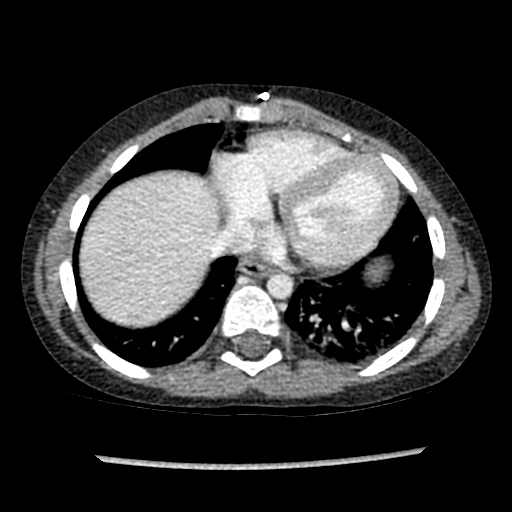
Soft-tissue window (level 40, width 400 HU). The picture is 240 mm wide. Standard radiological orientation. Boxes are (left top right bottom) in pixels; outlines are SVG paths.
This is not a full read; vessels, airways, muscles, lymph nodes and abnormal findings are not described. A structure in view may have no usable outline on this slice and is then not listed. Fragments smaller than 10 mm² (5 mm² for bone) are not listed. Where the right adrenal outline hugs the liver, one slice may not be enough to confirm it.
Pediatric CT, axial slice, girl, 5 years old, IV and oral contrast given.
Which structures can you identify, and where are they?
- Spinal canal: outline M249 330H254L262 335L265 341L263 353L254 358L242 357L237 351L238 338L243 333Z
- Right lung: outline M203 124H219L222 126L219 136L209 150L204 169L200 171L191 167H157L132 175L107 188V184L144 149L161 138Z; outline M143 335L150 338L149 346L150 351L153 353L152 355L146 353L140 357L130 360L118 353L116 349L117 344L125 346Z; outline M222 258H232L235 264L231 274L233 282L224 293L217 320L198 345L180 349V343L186 336L182 332H163L168 326L183 316L188 306L192 303L201 302L209 304L217 298L213 294L207 297L205 296L202 299L200 296L210 286L217 263Z
- Left lung: outline M409 200L425 223L431 247V283L423 305L404 335L373 355L355 363L338 362L320 355L302 343L284 322L283 314L289 298L305 279L333 276L350 269L354 270L357 284L364 291L370 294L383 292L400 266L396 252L379 246Z
- Heart: outline M265 129L316 132L373 156L390 169L398 187L397 207L384 235L371 250L329 273L298 275L225 248L222 201L214 180L212 156L236 138Z
- Esophagus: outline M247 259H255L268 264L270 267L268 275L264 278H254L241 273L238 270L237 266L240 262Z
- Right breast: outline M179 89H193L195 93L180 108L135 137L109 151L99 153L94 151L93 141L96 135L120 114L138 102Z
- Left breast: outline M324 93H333L344 97L398 123L409 132L411 136L410 144L406 147L389 145L371 133L328 113L320 108L313 100L315 95Z
- Liver: outline M164 170L199 174L216 197L218 215L207 269L184 303L164 319L140 329L115 325L95 311L80 281L79 257L86 226L96 206L117 187L138 176Z
- Bones: outline M66 262L71 267L75 285V299L74 307L72 309L65 298L59 276L60 267Z; (69 195 89 230); outline M96 345L103 347L123 360L139 367L147 374V376L144 378L131 377L114 369L98 354L94 347Z; (111 146 137 171); outline M275 349L279 351L281 357L270 365L260 369L254 375H251L245 370L225 361L221 357L223 354L231 352L242 361L259 362Z; outline M247 286H254L260 289L273 304L277 315L275 322L278 325L276 335L262 333L254 327L246 328L240 333L232 335L224 334L223 325L227 305L235 292Z; (237 107 259 120); outline M409 339L414 341L413 345L410 350L395 363L373 375H362L360 373L367 369L379 357L397 345Z; outline M384 154L392 157L406 170L415 184L416 189L414 191H412L402 183L386 164L382 157V155Z; outline M436 279L440 280L443 283L444 292L440 305L435 315L430 321H426L427 316L425 306L430 291L434 284V280Z; outline M431 218L435 219L438 222L443 233L445 251L441 257L434 252L430 239L428 221Z
- Skin surface: outline M210 83L301 86L347 96L398 122L439 161L477 224L489 261L492 288L484 327L467 357L452 374L429 387L362 409L173 408L137 403L100 392L75 378L51 356L32 325L21 286L24 238L40 197L71 154L108 120L158 93Z